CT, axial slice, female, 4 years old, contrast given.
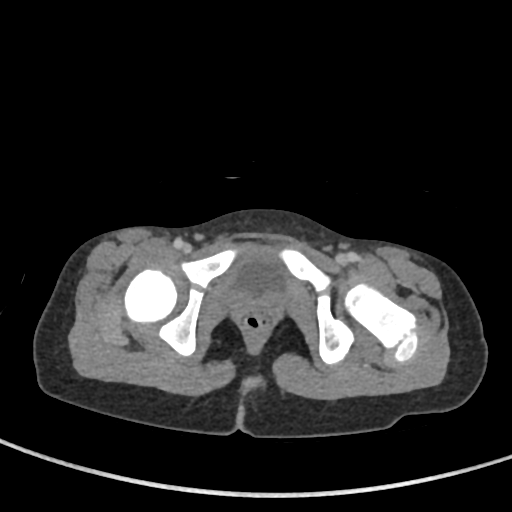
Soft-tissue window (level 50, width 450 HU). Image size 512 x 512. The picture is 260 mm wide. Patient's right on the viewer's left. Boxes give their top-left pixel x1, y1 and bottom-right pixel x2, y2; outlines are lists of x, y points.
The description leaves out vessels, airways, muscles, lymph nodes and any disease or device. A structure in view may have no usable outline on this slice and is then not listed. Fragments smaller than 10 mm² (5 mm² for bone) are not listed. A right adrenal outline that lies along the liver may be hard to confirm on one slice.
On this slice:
Urinary bladder: x1=229 y1=251 x2=286 y2=294
Rectum: x1=243 y1=315 x2=268 y2=338
Uterus and cervix: x1=247 y1=307 x2=265 y2=316
Right proximal femur: x1=125 y1=269 x2=176 y2=321
Left proximal femur: outline [361, 283, 373, 288, 380, 295, 414, 316, 417, 343, 414, 352, 406, 359, 399, 360, 395, 357, 392, 348, 384, 346, 346, 308, 345, 297, 347, 293, 351, 288]
Other bones: outline [191, 289, 194, 289, 203, 294, 201, 297, 195, 324, 195, 349, 189, 355, 182, 355, 164, 340, 159, 335, 159, 332, 164, 325, 179, 316, 186, 308]; outline [226, 250, 231, 250, 234, 252, 234, 256, 230, 264, 222, 273, 213, 277, 205, 287, 192, 282, 182, 268, 182, 264, 184, 263, 201, 260]; outline [284, 250, 294, 250, 299, 252, 326, 276, 329, 282, 325, 288, 318, 291, 309, 280, 300, 279, 296, 277, 290, 271, 281, 256]; x1=317 y1=295 x2=353 y2=364
Outer skin contour: outline [250, 209, 294, 212, 342, 234, 407, 246, 448, 265, 475, 304, 486, 342, 485, 371, 472, 395, 449, 411, 409, 417, 379, 431, 312, 439, 264, 440, 246, 435, 185, 433, 133, 423, 65, 403, 42, 389, 34, 367, 36, 327, 62, 268, 81, 245, 120, 228, 187, 226]